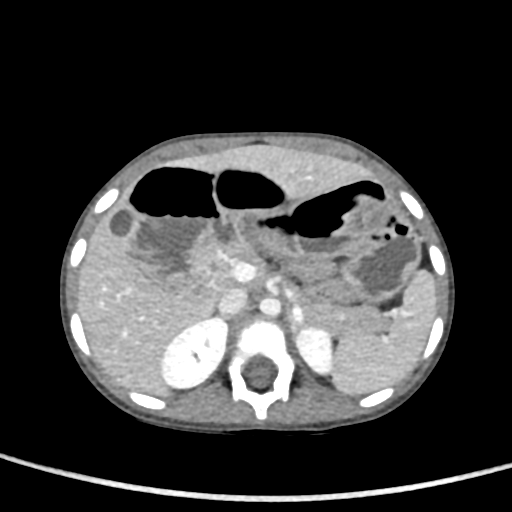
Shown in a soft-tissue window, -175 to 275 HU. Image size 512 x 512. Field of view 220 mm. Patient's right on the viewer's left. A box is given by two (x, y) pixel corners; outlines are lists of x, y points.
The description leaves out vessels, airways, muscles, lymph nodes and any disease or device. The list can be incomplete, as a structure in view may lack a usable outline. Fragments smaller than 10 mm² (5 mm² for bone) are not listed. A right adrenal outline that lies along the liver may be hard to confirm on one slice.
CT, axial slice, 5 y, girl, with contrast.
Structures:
- Vertebral canal: (242, 355)-(276, 388)
- Liver: outline (104, 215) (107, 236) (124, 246) (127, 256) (153, 285) (214, 305) (212, 315) (182, 327) (161, 350) (157, 373) (175, 394) (172, 397) (145, 393) (116, 382) (100, 366) (90, 346) (78, 301) (78, 280) (82, 260); outline (254, 144) (335, 156) (365, 166) (375, 173) (332, 183) (292, 199) (276, 179) (259, 169) (238, 165) (205, 169) (178, 163) (163, 163)
- Gallbladder: (106, 206)-(135, 240)
- Spleen: outline (421, 269) (429, 272) (434, 280) (435, 313) (413, 369) (400, 381) (369, 393) (349, 394) (339, 390) (332, 382) (338, 342) (352, 335) (385, 336) (400, 313) (405, 287)
- Stomach: outline (368, 176) (381, 180) (391, 198) (386, 203) (369, 203) (357, 210) (351, 219) (353, 227) (358, 232) (374, 230) (385, 221) (391, 210) (396, 209) (408, 217) (421, 243) (417, 268) (403, 287) (387, 299) (366, 302) (355, 293) (341, 270) (341, 265) (348, 258) (346, 256) (280, 257) (257, 244) (242, 227) (242, 218) (248, 212) (283, 208) (320, 190)
- Pancreas: outline (209, 245) (245, 248) (315, 302) (334, 306) (375, 306) (387, 316) (391, 326) (387, 331) (359, 333) (332, 333) (311, 326) (306, 322) (298, 302) (283, 278) (269, 277) (242, 260) (235, 261) (231, 267) (231, 275) (241, 285) (228, 288) (214, 285) (204, 277) (200, 265) (200, 253)
- Duodenum: outline (159, 164) (214, 172) (216, 203) (235, 224) (245, 242) (240, 246) (208, 243) (199, 249) (197, 264) (201, 277) (210, 286) (221, 290) (215, 301) (191, 297) (153, 282) (128, 253) (125, 243) (134, 235) (138, 220) (134, 208) (121, 198) (140, 174)
- Small bowel: outline (227, 167) (246, 168) (266, 174) (283, 188) (288, 198) (287, 202) (279, 207) (229, 214) (220, 206) (215, 193) (216, 175) (220, 170); outline (392, 199) (395, 200) (397, 207) (390, 208) (386, 212) (384, 219) (377, 226) (367, 230) (360, 230) (355, 226) (353, 221) (354, 217) (362, 208) (368, 205) (384, 206) (389, 203)
- Large bowel: outline (320, 259) (328, 259) (336, 264) (337, 272) (357, 298) (357, 303) (332, 304) (315, 300) (307, 293) (300, 281) (282, 263) (285, 260)
- Left adrenal: (286, 305)-(295, 339)
- Right kidney: outline (212, 317) (220, 317) (227, 324) (227, 338) (219, 364) (203, 382) (196, 386) (185, 389) (170, 387) (160, 373) (160, 361) (165, 348) (184, 329)
- Left kidney: (296, 328)-(332, 376)
- Bone: (70, 239)-(86, 266); (70, 313)-(89, 354); (94, 189)-(118, 212); (130, 392)-(164, 409); outline (257, 320) (271, 322) (282, 331) (285, 351) (293, 362) (287, 399) (284, 401) (279, 398) (273, 401) (267, 407) (266, 416) (263, 419) (256, 416) (255, 410) (248, 402) (233, 398) (232, 379) (229, 371) (229, 367) (239, 350) (237, 344) (242, 331) with a hole (258, 352) (271, 358) (278, 366) (278, 374) (273, 383) (274, 389) (262, 395) (249, 391) (240, 375) (240, 366) (246, 358); (360, 388)-(392, 406); (400, 192)-(422, 218); (424, 318)-(442, 357); (429, 246)-(445, 274)
- Body surface (skin): outline (266, 131) (313, 132) (351, 140) (384, 160) (418, 194) (443, 237) (453, 271) (453, 315) (441, 355) (421, 385) (397, 407) (377, 418) (330, 431) (200, 433) (140, 421) (113, 404) (91, 383) (66, 338) (60, 310) (60, 274) (72, 231) (95, 194) (116, 173) (150, 148) (191, 134)